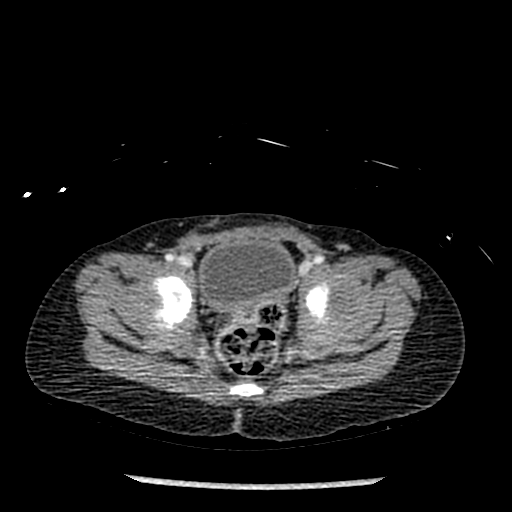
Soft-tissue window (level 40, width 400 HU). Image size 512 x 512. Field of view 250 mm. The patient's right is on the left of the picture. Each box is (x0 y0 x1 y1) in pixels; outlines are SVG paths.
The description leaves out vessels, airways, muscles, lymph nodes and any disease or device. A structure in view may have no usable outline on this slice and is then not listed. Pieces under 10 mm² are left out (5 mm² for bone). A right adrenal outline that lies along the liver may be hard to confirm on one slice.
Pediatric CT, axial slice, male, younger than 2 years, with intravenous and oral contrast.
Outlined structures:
[{"structure": "large bowel", "location": ["(232 298 288 332)"]},
{"structure": "bladder", "location": ["outline M247 240H268L286 248L295 265L290 289L234 305H211L205 302L198 290L199 266L203 256L220 244Z"]},
{"structure": "rectum", "location": ["outline M234 322L257 323L279 333V355L272 368L263 376L253 379L236 377L226 372L218 363L213 349L214 340L223 328Z"]},
{"structure": "bone", "location": ["(155 276 192 328)", "(230 384 262 395)", "(306 286 327 318)"]},
{"structure": "body surface (skin)", "location": ["outline M243 212L278 214L316 224L351 228L410 252L427 263L453 297L464 330L462 364L447 392L430 407L398 419L310 439L265 441L235 436L192 437L168 433L58 399L36 384L26 363L30 327L48 289L75 259L99 244L157 220Z"]}]